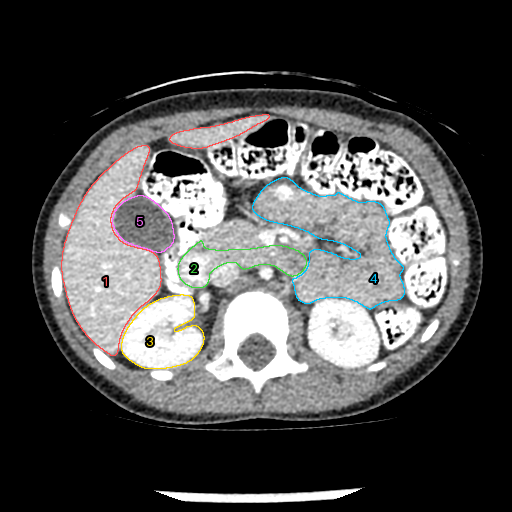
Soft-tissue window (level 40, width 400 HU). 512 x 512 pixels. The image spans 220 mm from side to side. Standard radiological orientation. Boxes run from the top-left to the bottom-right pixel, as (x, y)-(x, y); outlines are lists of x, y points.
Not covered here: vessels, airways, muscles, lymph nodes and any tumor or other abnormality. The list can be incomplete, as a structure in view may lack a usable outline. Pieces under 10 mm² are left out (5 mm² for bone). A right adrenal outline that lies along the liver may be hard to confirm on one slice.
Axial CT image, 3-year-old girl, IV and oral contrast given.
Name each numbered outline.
1: liver
2: duodenum
3: right kidney
4: small intestine
5: gallbladder
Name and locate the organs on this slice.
Liver: outline (141, 145) (147, 145) (149, 152) (137, 187) (115, 206) (110, 221) (121, 241) (157, 256) (161, 281) (156, 293) (131, 316) (121, 333) (117, 353) (110, 355) (85, 334) (72, 313) (62, 279) (62, 251) (76, 210) (88, 189) (116, 160); outline (262, 114) (268, 114) (269, 117) (239, 135) (207, 147) (184, 147) (172, 143) (169, 140) (172, 134) (179, 131) (214, 126) (241, 118). The gallbladder is at outline (137, 195) (143, 195) (153, 200) (168, 214) (171, 220) (174, 238) (171, 245) (164, 251) (156, 252) (128, 243) (114, 229) (112, 218) (116, 208) (123, 201). Pancreas at (204, 220)-(258, 248). The duodenum is at outline (200, 240) (206, 248) (216, 250) (249, 249) (269, 245) (287, 246) (302, 253) (306, 259) (306, 265) (300, 273) (291, 276) (269, 264) (259, 264) (243, 269) (235, 262) (227, 262) (209, 274) (205, 286) (191, 287) (180, 279) (177, 268) (182, 256). The small intestine is at outline (281, 177) (287, 177) (302, 189) (319, 196) (339, 192) (358, 202) (380, 203) (389, 220) (385, 235) (387, 243) (403, 266) (399, 275) (404, 287) (403, 296) (370, 309) (345, 297) (320, 298) (310, 303) (298, 300) (292, 279) (306, 269) (311, 250) (320, 249) (350, 259) (358, 258) (360, 254) (342, 243) (321, 239) (297, 227) (257, 215) (252, 209) (254, 200) (267, 184). The large intestine is at outline (275, 116) (329, 130) (371, 136) (383, 149) (400, 155) (419, 177) (425, 193) (422, 203) (436, 211) (445, 231) (448, 285) (436, 307) (421, 310) (423, 326) (398, 349) (389, 352) (384, 348) (374, 318) (374, 311) (383, 304) (410, 301) (404, 281) (406, 267) (397, 258) (388, 238) (391, 219) (385, 206) (380, 201) (359, 200) (339, 190) (331, 194) (316, 193) (298, 175) (269, 179) (226, 177) (223, 180) (228, 197) (225, 214) (180, 255) (175, 265) (179, 281) (195, 292) (175, 293) (164, 287) (160, 254) (175, 243) (176, 231) (167, 209) (140, 188) (151, 156) (158, 150) (172, 148) (204, 158) (207, 148) (237, 138). The right kidney is at outline (180, 294) (192, 297) (194, 317) (174, 330) (191, 325) (198, 326) (204, 336) (198, 353) (186, 363) (166, 368) (144, 368) (129, 360) (122, 353) (121, 342) (132, 320) (148, 304) (160, 298). Left kidney at outline (328, 299) (353, 302) (370, 316) (379, 335) (379, 353) (374, 361) (360, 367) (341, 367) (322, 358) (311, 348) (307, 338) (310, 312) (317, 302). The skeleton is at (51, 268)-(61, 295); (94, 349)-(114, 369); (152, 370)-(171, 380); outline (256, 291) (270, 294) (281, 303) (287, 313) (289, 329) (285, 341) (287, 354) (295, 362) (307, 365) (304, 371) (268, 378) (259, 390) (245, 377) (234, 376) (222, 380) (206, 368) (224, 348) (224, 315) (228, 306) (239, 295) with a hole (254, 332) (264, 335) (276, 348) (274, 358) (257, 372) (249, 369) (237, 355) (239, 344); (369, 362)-(384, 370); (422, 320)-(437, 341). Outer skin contour: outline (249, 86) (309, 87) (347, 92) (403, 112) (422, 124) (455, 166) (477, 214) (482, 245) (477, 299) (463, 332) (440, 363) (400, 395) (364, 413) (322, 421) (245, 421) (205, 425) (177, 425) (142, 417) (118, 406) (88, 383) (69, 363) (52, 337) (40, 310) (33, 282) (32, 250) (36, 223) (48, 193) (68, 162) (101, 126) (118, 114) (148, 100) (177, 92).